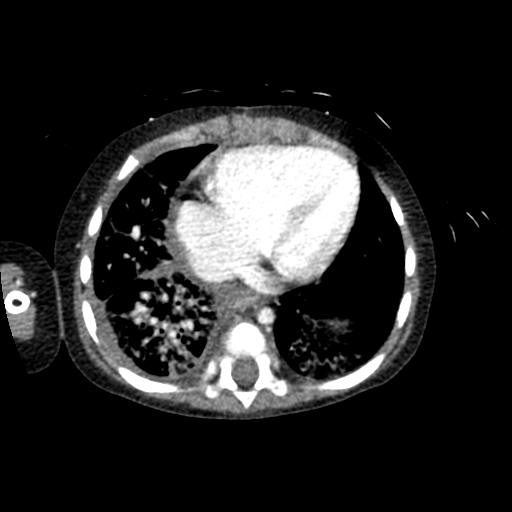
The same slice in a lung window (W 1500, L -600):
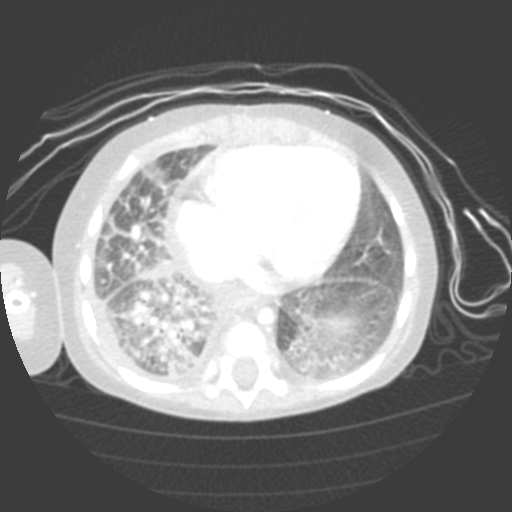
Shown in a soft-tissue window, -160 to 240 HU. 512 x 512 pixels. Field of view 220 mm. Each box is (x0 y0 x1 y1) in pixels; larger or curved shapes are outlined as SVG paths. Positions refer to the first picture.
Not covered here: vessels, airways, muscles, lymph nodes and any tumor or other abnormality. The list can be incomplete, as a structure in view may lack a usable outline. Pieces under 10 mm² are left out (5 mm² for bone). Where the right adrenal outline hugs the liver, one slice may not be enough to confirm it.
Transverse CT slice, girl under 2 years old, with intravenous and oral contrast.
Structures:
- Right lung: outline M200 143H210L214 148L193 172L191 196L173 210L168 247L178 268L213 295L217 320L205 349L189 369L180 374L156 377L143 372L125 356L106 321L92 287L94 243L110 201L141 164L166 150Z
- Heart: outline M254 143L302 144L335 150L351 162L359 180L353 220L330 261L311 279L273 294L262 293L237 280L221 283L201 281L186 265L174 237V221L182 203L196 201L209 204L211 201L201 181L209 162L226 148Z
- Esophagus: (228 290 261 310)
- Spinal canal: (230 357 259 385)
- Left lung: outline M366 176L387 202L403 243V289L391 330L380 347L361 362L349 361L334 351L327 341L316 338L299 340L282 353L274 337L280 297L292 288L319 279L333 261L354 224L362 181Z with a hole M330 319L346 321V330L339 333L330 331L326 326Z
- Skeleton: (5 290 29 313); (80 256 90 282); (82 301 97 341); (88 207 101 235); (118 156 137 179); outline M119 368H125L140 377L154 382L174 386L176 390L168 392L144 391L128 382L120 373Z; outline M241 323L254 326L261 334L264 341V348L261 353L269 358V371L273 377L272 381H282L286 387L282 395L276 394L268 387H263L256 391L253 399L246 407L232 390L219 385L222 369L220 363L225 357H229L232 359L230 374L236 385V390L238 392H250L255 389L254 386L259 377V368L255 357L249 353L236 354L228 348L227 342L231 332Z; outline M380 355H382L383 357L378 366L368 376L356 384L341 389L320 388V386L328 382L337 380L355 372Z; (390 198 403 224); (398 292 410 326); (405 248 415 275)
- Outer skin contour: outline M269 103L316 108L362 128L388 150L411 184L431 232L436 278L423 335L406 364L385 382L324 407L258 419H210L160 411L110 393L64 359L42 367L26 362L1 306V241L40 249L47 247L54 238L70 196L89 165L110 141L140 122L193 105Z